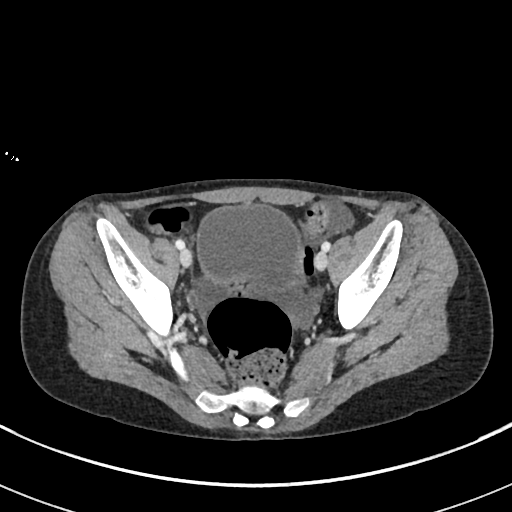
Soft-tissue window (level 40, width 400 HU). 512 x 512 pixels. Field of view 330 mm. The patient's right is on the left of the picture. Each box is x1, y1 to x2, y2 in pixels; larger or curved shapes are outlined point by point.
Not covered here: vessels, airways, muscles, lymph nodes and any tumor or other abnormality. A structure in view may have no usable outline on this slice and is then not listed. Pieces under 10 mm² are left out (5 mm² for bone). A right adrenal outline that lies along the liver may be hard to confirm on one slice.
Axial CT, male, 5 years old, contrast given.
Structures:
Large intestine: outline [168, 205, 185, 206, 191, 212, 191, 219, 181, 230, 175, 233, 157, 234, 152, 232, 146, 224, 148, 214, 154, 208]; outline [237, 279, 248, 279, 255, 282, 262, 288, 263, 294, 230, 295, 226, 291, 226, 285, 229, 282]; outline [318, 201, 321, 201, 327, 207, 328, 219, 324, 231, 315, 237, 313, 240, 314, 272, 310, 277, 306, 277, 302, 270, 302, 254, 306, 233, 304, 213, 310, 205]
Urinary bladder: outline [240, 204, 270, 206, 285, 214, 294, 225, 300, 242, 300, 265, 297, 277, 290, 285, 270, 288, 246, 277, 220, 282, 203, 271, 197, 253, 200, 222, 216, 208]
Rectum: outline [231, 296, 271, 300, 291, 320, 293, 337, 287, 352, 286, 369, 282, 380, 274, 388, 257, 384, 238, 385, 206, 331, 205, 321, 209, 311, 220, 300]
Bones: outline [101, 218, 107, 220, 117, 230, 145, 268, 167, 286, 172, 309, 172, 319, 167, 334, 159, 334, 148, 325, 116, 281, 96, 226]; x1=170 y1=351 x2=185 y2=377; outline [246, 387, 260, 388, 278, 401, 270, 407, 266, 405, 265, 413, 259, 414, 247, 413, 235, 403, 228, 403, 220, 411, 208, 412, 202, 409, 196, 402, 196, 399, 202, 392, 206, 392, 215, 396, 223, 396, 238, 392]; x1=233 y1=414 x2=248 y2=426; x1=258 y1=416 x2=273 y2=428; outline [301, 398, 305, 400, 306, 399, 307, 405, 297, 415, 287, 415, 284, 411, 286, 406, 290, 402]; outline [393, 220, 397, 220, 401, 224, 402, 233, 398, 257, 391, 277, 364, 317, 353, 327, 345, 328, 338, 316, 339, 287, 367, 257, 385, 227]
Skin surface: outline [221, 178, 289, 178, 359, 190, 392, 190, 417, 196, 433, 207, 467, 242, 487, 286, 493, 342, 489, 360, 479, 379, 457, 397, 396, 421, 347, 434, 270, 441, 218, 442, 159, 433, 87, 413, 49, 395, 31, 375, 20, 338, 24, 278, 42, 236, 68, 209, 88, 196]